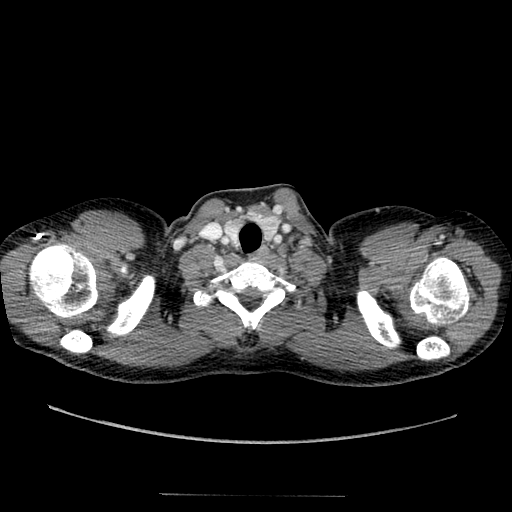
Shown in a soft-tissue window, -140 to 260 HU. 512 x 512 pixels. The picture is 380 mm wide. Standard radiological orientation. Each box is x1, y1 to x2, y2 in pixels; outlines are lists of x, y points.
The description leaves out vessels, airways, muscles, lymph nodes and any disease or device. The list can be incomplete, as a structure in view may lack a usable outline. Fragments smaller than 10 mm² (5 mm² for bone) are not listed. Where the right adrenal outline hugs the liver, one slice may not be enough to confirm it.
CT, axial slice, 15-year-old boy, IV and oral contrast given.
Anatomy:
- Vertebral canal: x1=238 y1=287 x2=263 y2=307
- Esophagus: x1=248 y1=249 x2=265 y2=259
- Bone: outline [56, 245, 65, 245, 84, 256, 96, 275, 97, 297, 95, 302, 86, 310, 67, 317, 56, 314, 48, 307, 49, 304, 36, 293, 34, 287, 37, 283, 32, 282, 30, 278, 35, 257, 42, 250]; x1=61 y1=330 x2=92 y2=352; outline [146, 276, 150, 276, 153, 279, 154, 287, 151, 300, 143, 315, 124, 338, 121, 339, 118, 337, 110, 337, 107, 328, 117, 318, 119, 305, 132, 296]; x1=194 y1=291 x2=211 y2=305; outline [246, 262, 263, 266, 273, 275, 272, 280, 279, 277, 295, 286, 290, 291, 280, 281, 277, 280, 274, 282, 273, 287, 282, 289, 285, 293, 284, 297, 260, 318, 254, 328, 251, 325, 245, 326, 241, 318, 220, 301, 215, 295, 217, 290, 215, 287, 211, 290, 209, 288, 213, 279, 236, 269] with a hole [227, 277, 230, 278, 233, 287, 238, 291, 249, 284, 257, 286, 261, 290, 271, 289, 272, 291, 267, 295, 264, 302, 250, 313, 230, 292, 221, 289, 219, 281]; outline [361, 291, 367, 292, 375, 300, 379, 308, 391, 318, 392, 327, 399, 340, 395, 345, 390, 347, 387, 346, 379, 342, 370, 333, 358, 305, 358, 293]; outline [438, 258, 446, 258, 458, 267, 463, 276, 468, 296, 466, 311, 455, 319, 444, 323, 429, 321, 424, 312, 416, 313, 410, 302, 410, 293, 413, 287, 427, 272, 426, 269, 429, 264]; x1=416 y1=337 x2=449 y2=359
- Body surface (skin): outline [274, 184, 294, 188, 323, 226, 350, 214, 382, 206, 406, 206, 436, 216, 464, 211, 482, 220, 511, 255, 509, 297, 493, 341, 468, 363, 440, 375, 384, 387, 354, 387, 283, 372, 222, 373, 169, 383, 135, 385, 71, 369, 25, 349, 16, 340, 1, 294, 0, 243, 18, 228, 99, 198, 136, 202, 173, 220, 212, 192]